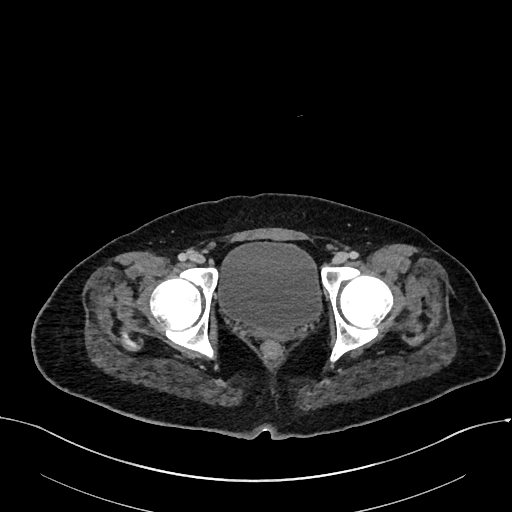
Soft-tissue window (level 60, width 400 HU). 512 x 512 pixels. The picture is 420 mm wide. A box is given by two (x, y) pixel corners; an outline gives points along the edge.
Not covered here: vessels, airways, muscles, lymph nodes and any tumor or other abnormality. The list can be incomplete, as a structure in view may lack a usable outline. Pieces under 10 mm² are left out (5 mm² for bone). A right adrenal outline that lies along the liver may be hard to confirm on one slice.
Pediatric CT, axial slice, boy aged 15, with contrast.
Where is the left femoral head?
At (340, 275)-(393, 328); (416, 322)-(423, 332).
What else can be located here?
- Urinary bladder: outline (250, 242) (289, 243) (311, 256) (321, 297) (321, 310) (316, 318) (285, 332) (273, 332) (240, 323) (222, 311) (218, 295) (222, 263) (231, 250)
- Rectum: (261, 339)-(283, 361)
- Right femoral head: outline (123, 332) (127, 334) (130, 340) (137, 343) (141, 348) (138, 350) (126, 349) (122, 345) (121, 340) (121, 334); (150, 277)-(201, 330)
- Other bones: outline (189, 268) (214, 268) (217, 271) (217, 282) (211, 293) (209, 313) (207, 317) (207, 338) (213, 351) (211, 356) (175, 343) (166, 335) (168, 330) (181, 331) (191, 327) (202, 313) (200, 291) (193, 283) (180, 275) (183, 271); outline (345, 266) (356, 269) (359, 274) (351, 279) (341, 291) (339, 297) (341, 311) (345, 318) (354, 326) (362, 329) (375, 328) (377, 334) (369, 341) (344, 352) (339, 357) (332, 360) (332, 350) (337, 336) (336, 319) (330, 294) (322, 282) (321, 273) (322, 269) (325, 267)
- Skin surface: outline (267, 192) (330, 200) (396, 220) (424, 234) (471, 273) (493, 309) (505, 343) (500, 367) (486, 379) (382, 419) (334, 433) (287, 439) (266, 434) (244, 439) (211, 431) (147, 423) (67, 393) (40, 372) (30, 340) (34, 321) (58, 283) (77, 264) (109, 242) (175, 210) (230, 196)